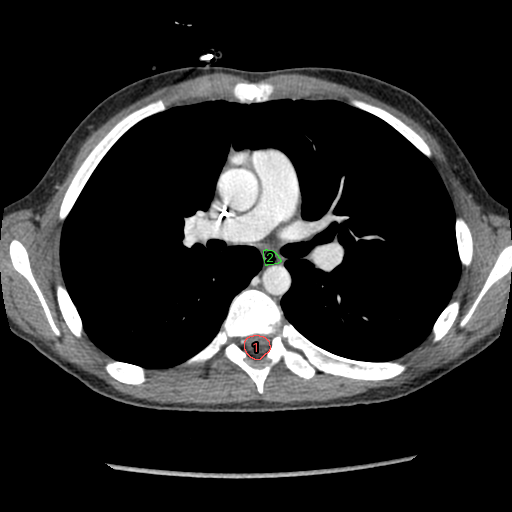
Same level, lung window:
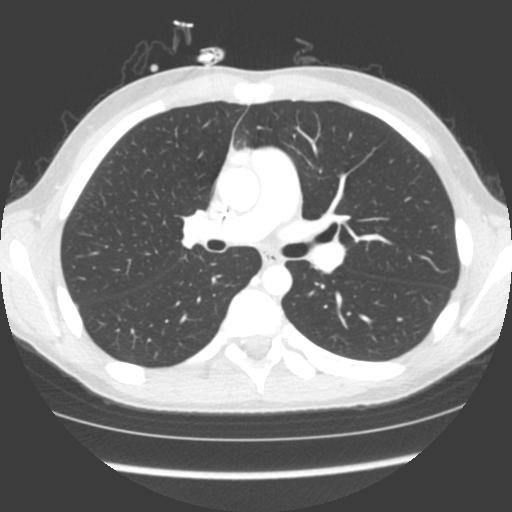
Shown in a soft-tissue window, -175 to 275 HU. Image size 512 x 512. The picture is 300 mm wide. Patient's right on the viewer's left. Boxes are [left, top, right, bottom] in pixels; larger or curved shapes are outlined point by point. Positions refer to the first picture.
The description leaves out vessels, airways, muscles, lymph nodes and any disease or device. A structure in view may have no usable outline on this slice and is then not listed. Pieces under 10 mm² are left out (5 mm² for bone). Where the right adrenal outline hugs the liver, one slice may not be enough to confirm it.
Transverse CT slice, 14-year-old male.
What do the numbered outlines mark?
1: spinal canal
2: esophagus
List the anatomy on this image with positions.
- Right lung: outline 218,100 238,104 231,116 231,143 207,208 197,209 183,218 181,243 186,248 195,244 206,247 210,240 220,240 227,247 251,246 261,257 261,267 233,296 217,332 196,353 169,367 143,367 120,361 90,338 78,307 68,292 60,262 64,223 98,165 132,127 171,108
- Spinal canal: [244, 335, 270, 359]
- Left lung: outline 274,100 333,100 382,120 430,162 445,188 455,218 453,231 459,277 429,332 398,357 367,361 333,353 301,333 284,313 282,298 292,286 292,275 286,261 306,260 315,269 329,274 343,261 346,248 338,240 336,232 330,241 314,243 301,257 287,257 282,249 287,244 311,242 332,223 343,224 350,217 334,211 344,191 345,173 339,177 337,192 327,210 318,219 305,219 302,216 300,181 290,157 270,145 255,149 246,145 246,107 with a hole 302,131 314,140 315,151 301,133 with a hole 348,228 357,235 377,233 387,241 356,242
- Esophagus: [263, 249, 281, 265]
- Skeleton: outline 14,240 18,241 24,247 27,253 31,273 45,300 53,322 59,332 58,334 56,334 51,328 41,302 31,284 23,275 14,268 12,264 9,248 10,244; outline 59,288 66,292 79,316 81,321 79,335 75,335 72,332 62,315 57,294; outline 160,101 163,104 163,109 146,115 135,122 110,146 89,175 68,212 62,217 60,215 60,208 64,196 78,170 94,148 122,120 134,112; [107, 362, 143, 384]; outline 247,290 262,292 279,310 280,317 274,323 269,324 271,327 270,331 268,333 253,333 243,336 229,336 226,334 225,342 210,357 193,361 192,359 207,348 220,333 226,331 224,324 234,300; outline 231,344 235,345 245,354 243,360 250,367 259,370 267,366 269,368 269,371 263,382 262,392 258,391 255,382 248,373 226,355 226,348; [235, 83, 271, 100]; outline 276,337 280,339 284,349 287,352 299,355 314,370 314,374 310,378 302,377 293,372 287,366 284,355 282,354 275,362 273,362 272,359 268,357 267,355 272,347 272,341; outline 285,325 291,325 313,345 336,356 359,362 391,363 400,366 402,370 392,377 379,380 355,379 326,372 311,363 301,348 290,344 288,338 282,334; outline 355,102 361,102 369,106 379,108 399,120 422,139 428,147 429,153 424,153 387,121 374,113 356,105 354,103; outline 454,303 457,304 458,307 455,318 446,333 437,340 435,338 436,333 434,330 434,325 442,312 448,306; [456, 221, 472, 264]; outline 508,246 510,246 511,251 511,262 508,272 495,281 487,289 477,303 469,319 463,325 461,325 462,320 469,312 480,294 499,255
- Outer skin contour: outline 200,61 210,67 225,65 248,71 300,67 348,70 392,84 419,100 450,133 482,184 510,215 510,299 493,341 433,382 388,401 287,411 214,412 152,409 116,401 92,390 21,338 12,328 1,299 2,213 40,180 75,128 102,101 151,74 184,68